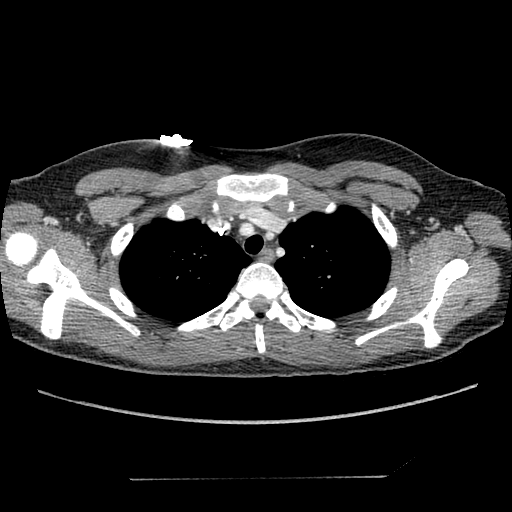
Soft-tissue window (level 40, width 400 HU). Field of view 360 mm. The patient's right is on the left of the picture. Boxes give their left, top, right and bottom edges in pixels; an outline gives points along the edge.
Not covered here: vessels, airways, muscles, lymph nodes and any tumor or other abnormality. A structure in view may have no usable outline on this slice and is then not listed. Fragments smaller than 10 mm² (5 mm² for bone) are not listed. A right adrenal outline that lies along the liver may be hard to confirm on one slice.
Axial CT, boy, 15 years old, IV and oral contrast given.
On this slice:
- Right lung: outline (159, 220) (196, 220) (218, 236) (231, 238) (250, 258) (240, 269) (225, 298) (190, 319) (177, 321) (145, 311) (130, 298) (122, 285) (120, 263) (124, 252) (141, 229); 47.0 cm²
- Spinal canal: outline (257, 296) (263, 296) (269, 301) (270, 304) (268, 310) (262, 314) (254, 312) (250, 306) (251, 300)
- Esophagus: left=260, top=248, right=274, bottom=261
- Left lung: outline (342, 208) (351, 208) (361, 214) (381, 237) (389, 255) (389, 271) (382, 291) (372, 303) (356, 311) (326, 317) (301, 307) (290, 295) (280, 274) (280, 259) (286, 254) (280, 244) (280, 235) (290, 224) (308, 214) (330, 215); 46.2 cm²
- Bones: outline (16, 233) (28, 234) (35, 240) (35, 253) (26, 263) (16, 264) (12, 261) (4, 261) (8, 258) (6, 253) (7, 241) (13, 234); outline (50, 249) (54, 250) (60, 262) (75, 274) (81, 289) (88, 297) (114, 312) (128, 323) (131, 328) (136, 328) (139, 333) (137, 335) (133, 334) (113, 318) (77, 298) (67, 298) (64, 302) (59, 336) (52, 338) (45, 335) (41, 330) (43, 304) (54, 290) (45, 282) (36, 284) (29, 282) (27, 274) (40, 263) (45, 253); outline (111, 288) (118, 290) (129, 301) (134, 315) (128, 315) (124, 313) (114, 303) (110, 295); outline (128, 224) (132, 226) (133, 234) (121, 251) (116, 254) (112, 253) (111, 245) (113, 237) (120, 229); outline (173, 204) (178, 205) (183, 211) (182, 219) (172, 219) (168, 216) (168, 210); outline (234, 292) (238, 295) (238, 298) (224, 312) (222, 317) (224, 318) (226, 314) (234, 312) (242, 301) (248, 300) (248, 306) (253, 312) (253, 315) (250, 318) (246, 318) (243, 316) (237, 323) (225, 330) (223, 330) (218, 323) (215, 324) (213, 322) (208, 327) (201, 329) (195, 328) (188, 331) (179, 328) (184, 323) (189, 322) (219, 306) (226, 300) (230, 293); outline (264, 174) (275, 174) (286, 178) (287, 192) (285, 194) (277, 193) (265, 201) (249, 199) (241, 201) (229, 195) (222, 195) (217, 192) (218, 180) (225, 176) (255, 176); outline (257, 263) (267, 264) (276, 272) (280, 278) (282, 284) (281, 291) (274, 298) (268, 299) (261, 293) (256, 294) (252, 298) (249, 298) (245, 297) (236, 289) (241, 275) (244, 271) (251, 265); outline (257, 325) (261, 326) (264, 336) (265, 349) (262, 352) (258, 350) (258, 347) (255, 342) (255, 327); outline (284, 292) (287, 293) (290, 300) (295, 305) (306, 312) (330, 320) (333, 323) (333, 326) (328, 329) (320, 330) (310, 329) (306, 325) (302, 325) (296, 332) (284, 325) (280, 321) (280, 318) (278, 316) (270, 319) (266, 315) (266, 312) (275, 301) (279, 304) (286, 315) (292, 316) (294, 318) (296, 317) (294, 313) (281, 299) (281, 296); left=326, top=203, right=334, bottom=211; outline (455, 259) (463, 260) (467, 264) (468, 270) (464, 275) (457, 278) (449, 285) (445, 292) (447, 294) (443, 296) (442, 302) (434, 314) (432, 320) (434, 324) (433, 328) (440, 338) (437, 344) (430, 347) (425, 345) (424, 328) (418, 322) (405, 324) (403, 327) (389, 328) (390, 334) (388, 335) (380, 332) (359, 344) (356, 343) (356, 340) (361, 336) (385, 328) (396, 322) (404, 322) (417, 315) (430, 301) (435, 279) (439, 271) (446, 264); outline (392, 288) (395, 288) (396, 295) (387, 309) (376, 318) (368, 319) (376, 301) (383, 294); outline (374, 207) (376, 207) (392, 225) (396, 234) (395, 245) (393, 246) (388, 243) (374, 224) (372, 217) (372, 210)
- Skin surface: outline (341, 133) (368, 134) (391, 140) (439, 168) (485, 184) (502, 196) (510, 216) (510, 295) (503, 317) (494, 330) (454, 355) (434, 363) (348, 375) (290, 377) (130, 373) (52, 357) (23, 345) (15, 337) (1, 296) (0, 229) (8, 193) (18, 179) (86, 150) (125, 140) (178, 136) (196, 144) (253, 149)